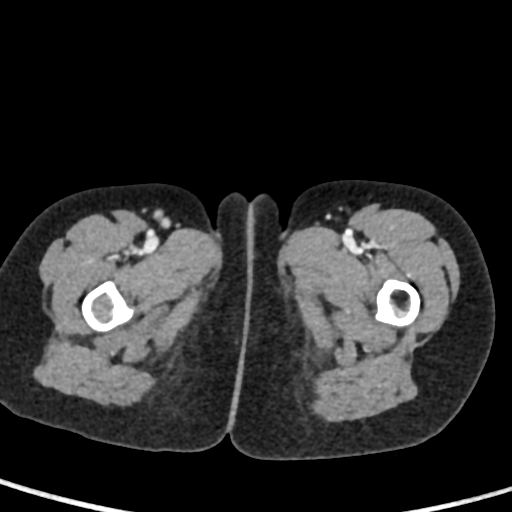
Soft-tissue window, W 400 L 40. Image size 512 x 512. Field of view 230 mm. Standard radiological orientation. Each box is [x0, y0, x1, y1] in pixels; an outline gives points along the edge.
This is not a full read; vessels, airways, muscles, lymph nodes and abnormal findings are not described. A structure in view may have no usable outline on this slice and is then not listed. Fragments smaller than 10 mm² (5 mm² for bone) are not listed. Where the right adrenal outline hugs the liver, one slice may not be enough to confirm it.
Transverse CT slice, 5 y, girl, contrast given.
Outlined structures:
Right proximal femur: [82, 282, 132, 331]; about 3.4 cm² on this slice
Left proximal femur: [377, 280, 420, 325]; about 3.2 cm² on this slice
Outer skin contour: outline 336,180 393,182 428,191 461,215 479,244 493,290 493,338 486,362 467,400 438,433 417,445 384,453 274,461 251,457 228,445 189,453 119,447 48,427 1,409 1,257 51,204 89,188 143,183 174,185 209,203 236,194 262,195 286,203 314,186